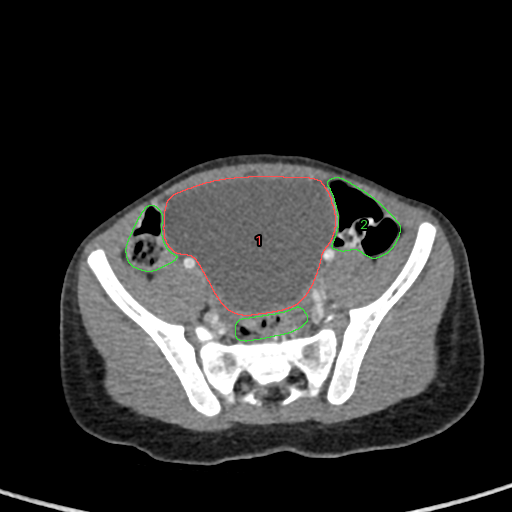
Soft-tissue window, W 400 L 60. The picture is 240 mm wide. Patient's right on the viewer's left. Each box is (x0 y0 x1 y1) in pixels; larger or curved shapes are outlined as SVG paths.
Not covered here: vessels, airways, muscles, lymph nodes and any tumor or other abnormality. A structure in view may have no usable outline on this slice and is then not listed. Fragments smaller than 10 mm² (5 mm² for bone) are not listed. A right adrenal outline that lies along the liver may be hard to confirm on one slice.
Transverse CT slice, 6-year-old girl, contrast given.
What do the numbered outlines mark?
1: bladder
2: large bowel
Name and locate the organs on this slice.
[{"structure": "large bowel", "location": ["outline M148 205H154L160 210L162 214L161 234L163 241L166 247L177 256L172 262L152 271H145L133 267L128 262L125 252L132 229L141 212Z", "outline M297 306L302 308L307 315V321L298 329L288 333L260 339L245 341L236 338L235 324L239 319L283 312Z", "outline M334 177L342 178L366 192L399 223V236L387 253L371 258L356 249L341 251L332 248L338 216L327 181Z"]},
{"structure": "bladder", "location": ["outline M248 176L320 180L331 198L335 227L321 255L313 283L297 304L277 311L242 315L228 310L220 302L193 257L176 253L168 246L163 226L166 202L173 194L213 180Z"]},
{"structure": "bone", "location": ["outline M98 249L103 251L117 280L134 300L162 321L183 327V336L194 349L197 366L219 403L217 413L206 415L191 404L180 379L158 345L104 289L87 261L89 255Z", "outline M198 327L211 334V342L225 346L279 344L284 340L311 337L323 329H330L336 342L335 354L314 395L310 393L311 386L306 373L292 361L288 363L290 368L282 379L265 384H261L243 368L235 378L231 392L226 395L208 381L204 372L200 350L209 341L200 340L196 333Z", "(244 394 256 403)", "(283 388 302 404)", "outline M424 222L435 228V234L423 267L378 324L363 355L352 393L340 404L330 402L328 390L344 333L350 323V310L374 302L390 287L406 264L419 227Z"]},
{"structure": "body surface (skin)", "location": ["outline M246 153L292 154L328 162L421 201L451 223L463 243L469 263L485 361L479 393L469 410L453 425L412 445L345 457L323 459L277 454L218 465H186L161 461L129 447L103 441L75 422L62 397L58 362L61 291L74 252L99 224L172 176L207 160Z"]}]